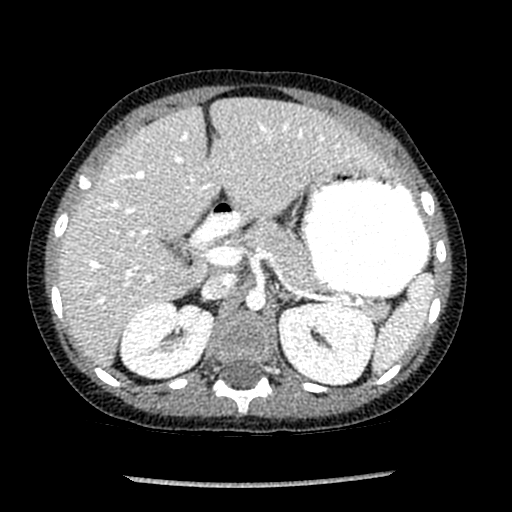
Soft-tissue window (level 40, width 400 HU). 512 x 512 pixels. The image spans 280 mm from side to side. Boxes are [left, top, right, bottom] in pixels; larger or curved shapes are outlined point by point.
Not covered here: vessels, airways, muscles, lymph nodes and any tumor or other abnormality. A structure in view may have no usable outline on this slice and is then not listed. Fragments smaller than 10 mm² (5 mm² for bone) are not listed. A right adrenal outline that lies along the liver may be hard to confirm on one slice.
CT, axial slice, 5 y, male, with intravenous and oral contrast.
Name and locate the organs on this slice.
- Liver: outline 225,98 282,100 323,112 351,129 391,173 351,166 322,171 281,211 250,221 222,190 183,238 164,231 156,235 161,251 187,270 189,291 177,299 157,299 135,308 121,326 111,366 96,363 86,355 72,333 60,285 60,251 72,218 114,152 153,121 178,110 199,106 210,146 214,136 210,107 214,101
- Right kidney: outline 157,302 170,302 178,309 193,305 206,310 213,318 213,327 201,357 195,364 170,377 149,378 125,366 120,354 120,343 128,320 140,309
- Gallbladder: outline 165,233 172,236 185,248 189,256 189,260 187,263 175,261 164,251 160,245 158,238 161,234
- Duodenum: outline 217,202 227,202 232,205 241,217 240,225 236,231 216,241 207,249 207,276 204,280 195,284 190,274 192,257 189,238
- Spinal canal: outline 242,358 251,359 255,361 259,366 259,374 257,378 251,384 246,386 232,384 227,380 225,376 225,368 227,364 233,360
- Pancreas: outline 264,221 277,224 296,240 322,289 303,291 293,287 281,276 274,259 265,248 260,245 248,245 239,242 240,236 248,227; outline 375,301 386,301 390,304 386,316 381,321 378,321 362,307 367,303
- Left kidney: outline 313,303 351,306 372,321 375,332 373,349 362,373 354,381 342,385 320,383 302,374 286,357 279,336 280,316 290,308
- Stomach: outline 336,170 370,171 395,180 411,194 423,216 431,245 430,258 397,296 366,298 337,291 327,286 314,268 302,230 306,198 310,186 319,176
- Spleen: outline 425,273 432,276 433,288 427,312 418,332 406,350 391,366 374,374 372,372 374,353 382,328 404,301 413,282
- Skeleton: [51, 287, 62, 317]; [54, 214, 68, 236]; [79, 176, 90, 189]; [95, 368, 119, 386]; [170, 379, 186, 388]; outline 262,378 265,378 267,380 271,392 265,397 256,396 252,398 248,402 247,409 245,411 239,411 237,403 230,397 217,396 216,390 214,389 214,385 219,380 221,380 229,388 233,390 250,390 253,389; [304, 382, 325, 392]; [375, 365, 399, 384]; [421, 192, 434, 214]; [429, 299, 440, 322]; [436, 240, 446, 261]
- Outer skin contour: outline 208,69 302,72 325,77 362,92 398,120 445,190 457,216 465,247 466,283 461,316 438,366 408,399 393,410 351,427 317,433 256,435 233,431 155,431 110,417 92,406 67,381 48,351 30,306 27,260 32,228 49,189 96,123 120,99 156,80